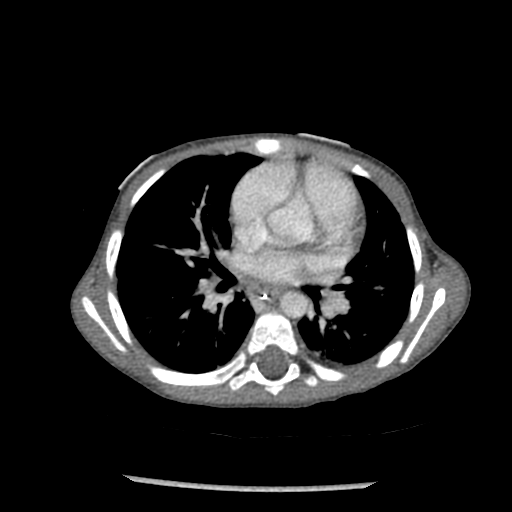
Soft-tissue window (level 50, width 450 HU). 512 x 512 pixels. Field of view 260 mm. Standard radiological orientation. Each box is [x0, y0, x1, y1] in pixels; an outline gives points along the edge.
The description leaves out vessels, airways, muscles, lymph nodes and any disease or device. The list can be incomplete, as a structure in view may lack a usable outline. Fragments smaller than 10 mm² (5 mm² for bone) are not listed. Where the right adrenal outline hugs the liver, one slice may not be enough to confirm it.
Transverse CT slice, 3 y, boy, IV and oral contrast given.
Anatomy:
Right lung at outline 235,152 246,152 262,159 235,185 229,206 231,243 227,249 218,247 214,251 218,260 235,277 236,284 221,293 216,290 217,280 214,277 202,278 197,292 203,295 202,306 214,312 219,305 225,307 234,298 235,291 243,291 255,318 242,344 228,362 202,373 177,371 160,364 138,343 118,300 115,267 124,226 135,204 174,164 200,154 227,155 with a hole 202,239 210,248 207,256 186,258 178,253 183,248 197,250; 55.3 cm². The heart is at outline 283,159 316,161 341,170 357,189 365,213 363,238 354,256 339,269 300,286 268,281 248,272 237,261 231,243 231,202 237,183 253,167; 36.3 cm². The esophagus is at [253, 284, 281, 304]; 1.1 cm². Spinal canal: [259, 344, 287, 377]. The left lung is at outline 356,176 371,181 397,211 405,228 413,262 413,290 407,315 394,336 370,357 346,365 308,348 298,331 298,323 304,317 309,320 315,318 323,334 329,321 339,314 346,314 351,307 344,291 336,286 353,281 346,273 346,266 360,250 366,232 366,209 354,182; [302, 286, 321, 306]; 26.9 cm². Bones: outline 84,297 91,302 100,319 115,339 124,348 123,350 119,349 114,344 100,324 86,311 83,303; outline 115,232 118,232 121,237 113,269 110,274 106,266 106,252 110,238; outline 109,294 111,294 114,297 119,305 125,320 129,341 125,340 115,324 109,306; outline 159,171 162,171 162,174 146,189 135,202 132,203 132,198 139,188; outline 242,353 244,355 242,367 235,370 230,377 217,384 172,384 159,379 153,371 158,368 190,375 204,374 225,367 234,361; outline 252,363 256,365 258,371 264,378 270,382 277,382 281,380 287,373 291,364 295,364 297,366 298,375 293,379 284,382 282,384 283,387 275,394 266,389 270,387 269,385 257,382 255,380 249,380 239,387 232,389 230,385 231,380 247,372 250,369 250,365; [248, 314, 297, 353]; [256, 139, 279, 153]; [308, 377, 316, 385]; [312, 364, 340, 380]; [352, 165, 368, 175]; [378, 342, 401, 367]; outline 440,288 443,288 445,291 443,303 428,320 407,359 404,362 401,361 406,350 430,312 435,293; [408, 230, 421, 270]; [410, 285, 423, 320]. The skin surface is at outline 267,132 306,133 338,140 393,170 407,187 430,235 464,270 469,283 467,306 454,328 428,356 403,374 366,391 295,408 225,408 163,397 115,368 86,341 72,316 74,290 94,255 124,180 139,164 158,153 191,142.